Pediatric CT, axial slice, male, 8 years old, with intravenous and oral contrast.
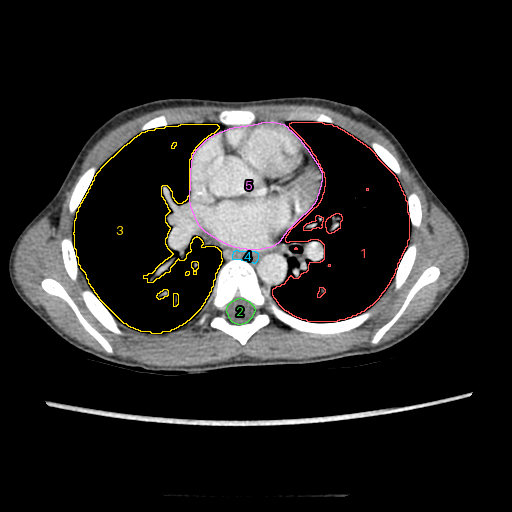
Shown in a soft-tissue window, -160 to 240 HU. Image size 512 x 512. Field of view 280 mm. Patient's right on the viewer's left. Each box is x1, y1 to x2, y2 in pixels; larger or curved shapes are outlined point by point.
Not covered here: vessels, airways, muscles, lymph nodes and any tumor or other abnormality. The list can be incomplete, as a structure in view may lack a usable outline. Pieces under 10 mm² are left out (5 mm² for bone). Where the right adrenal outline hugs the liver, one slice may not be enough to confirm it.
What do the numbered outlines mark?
1: left lung
2: vertebral canal
3: right lung
4: esophagus
5: heart
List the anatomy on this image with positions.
[{"structure": "right lung", "location": ["outline [180, 124, 217, 124, 219, 128, 191, 154, 187, 199, 177, 203, 170, 189, 166, 185, 161, 187, 161, 195, 170, 210, 165, 216, 170, 227, 165, 243, 173, 254, 143, 277, 152, 282, 168, 272, 178, 258, 183, 260, 186, 257, 196, 236, 202, 240, 202, 247, 217, 247, 222, 261, 201, 308, 182, 325, 170, 331, 151, 333, 123, 323, 94, 292, 78, 264, 74, 248, 74, 220, 94, 176, 124, 145, 141, 132]"], "area": "area 58.8 cm²"},
{"structure": "heart", "location": ["outline [261, 122, 287, 126, 318, 164, 322, 181, 315, 203, 278, 243, 261, 249, 239, 248, 216, 239, 198, 225, 189, 202, 191, 160, 195, 150, 214, 134]"], "area": "area 39.4 cm²"},
{"structure": "vertebral canal", "location": ["x1=226 y1=298 x2=255 y2=324"]},
{"structure": "esophagus", "location": ["x1=232 y1=250 x2=258 y2=263"]},
{"structure": "left lung", "location": ["outline [291, 122, 332, 124, 352, 135, 369, 147, 395, 175, 407, 201, 409, 239, 393, 277, 372, 305, 345, 319, 307, 321, 284, 310, 272, 295, 272, 289, 283, 284, 290, 275, 297, 278, 308, 269, 309, 262, 319, 262, 324, 258, 324, 245, 317, 239, 285, 241, 290, 229, 318, 204, 325, 185, 324, 173, 316, 157, 289, 126] with a hole [336, 213, 342, 217, 340, 227, 329, 233, 325, 222] with a hole [317, 215, 323, 218, 322, 226, 304, 230, 303, 227, 315, 221]"], "area": "area 49.1 cm²"},
{"structure": "bone", "location": ["outline [48, 278, 55, 280, 65, 290, 75, 304, 82, 317, 104, 338, 109, 344, 111, 351, 106, 350, 86, 330, 71, 306, 64, 299, 59, 296, 48, 293, 42, 287, 41, 283]", "x1=61 y1=240 x2=76 y2=278", "outline [89, 170, 93, 170, 91, 180, 80, 201, 72, 210, 69, 206, 69, 201, 73, 191, 81, 177]", "outline [86, 292, 91, 293, 107, 310, 118, 330, 117, 333, 104, 326, 89, 310, 83, 297, 83, 295]", "x1=144 y1=116 x2=166 y2=128", "outline [258, 315, 266, 315, 269, 321, 255, 331, 244, 344, 242, 344, 233, 336, 211, 325, 215, 318, 220, 317, 223, 318, 230, 325, 241, 326, 252, 323]", "x1=214 y1=259 x2=264 y2=307", "x1=221 y1=111 x2=253 y2=124", "outline [272, 306, 293, 318, 313, 324, 342, 322, 363, 315, 365, 315, 366, 317, 361, 323, 348, 330, 331, 334, 320, 334, 303, 331, 286, 323, 277, 316]", "x1=318 y1=114 x2=330 y2=121", "x1=373 y1=144 x2=399 y2=172", "outline [432, 266, 436, 267, 439, 270, 439, 275, 437, 278, 434, 281, 422, 286, 414, 294, 398, 318, 383, 335, 376, 342, 374, 342, 373, 339, 376, 333, 393, 319, 401, 309, 407, 295, 420, 276, 426, 269]", "outline [411, 247, 414, 247, 416, 251, 414, 262, 404, 282, 398, 287, 398, 267, 405, 253]", "x1=408 y1=195 x2=421 y2=225"]},
{"structure": "body surface (skin)", "location": ["outline [287, 97, 339, 102, 373, 117, 398, 141, 460, 226, 467, 243, 465, 270, 443, 302, 414, 332, 382, 351, 317, 363, 253, 365, 202, 373, 156, 372, 112, 365, 79, 349, 55, 332, 23, 301, 10, 276, 12, 249, 23, 230, 54, 196, 86, 142, 104, 123, 124, 110, 164, 99, 248, 101]"]}]